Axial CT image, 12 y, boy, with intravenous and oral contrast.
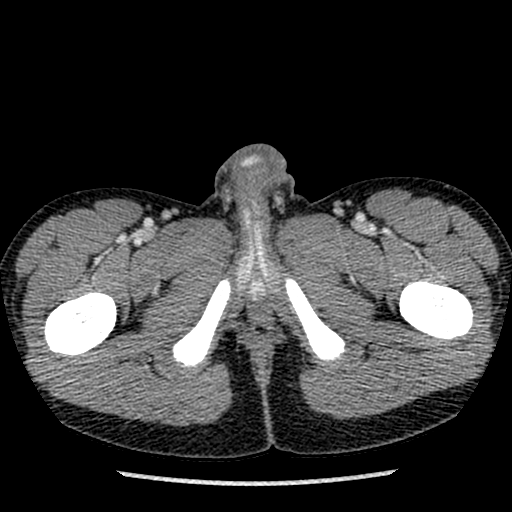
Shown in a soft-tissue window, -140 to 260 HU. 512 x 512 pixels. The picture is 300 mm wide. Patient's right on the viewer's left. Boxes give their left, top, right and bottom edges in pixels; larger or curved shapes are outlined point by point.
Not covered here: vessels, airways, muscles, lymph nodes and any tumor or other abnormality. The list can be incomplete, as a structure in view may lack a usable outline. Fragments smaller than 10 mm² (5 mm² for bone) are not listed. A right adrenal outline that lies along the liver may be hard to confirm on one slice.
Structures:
- Right proximal femur: outline (91, 292) (109, 296) (113, 300) (115, 322) (112, 329) (103, 339) (86, 351) (74, 354) (53, 351) (45, 335) (48, 316) (63, 303)
- Left proximal femur: outline (413, 282) (437, 284) (452, 288) (462, 294) (471, 308) (472, 319) (469, 329) (458, 336) (441, 338) (410, 323) (401, 314) (399, 301) (402, 290)
- Other bones: outline (223, 280) (229, 284) (229, 297) (215, 327) (207, 352) (196, 364) (186, 365) (175, 358) (174, 346) (201, 319) (212, 294); outline (288, 280) (293, 280) (297, 284) (318, 318) (343, 341) (343, 351) (335, 358) (322, 359) (313, 351) (286, 291) (286, 282)
- Outer skin contour: outline (251, 144) (274, 148) (284, 159) (298, 190) (308, 198) (320, 198) (371, 178) (411, 176) (445, 182) (478, 202) (510, 240) (510, 298) (495, 345) (471, 393) (443, 426) (397, 445) (353, 455) (305, 457) (272, 451) (234, 461) (185, 461) (138, 455) (82, 437) (69, 429) (46, 402) (20, 355) (1, 298) (1, 253) (19, 229) (48, 202) (71, 192) (92, 188) (133, 188) (184, 202) (198, 202) (211, 191) (222, 164) (233, 153)